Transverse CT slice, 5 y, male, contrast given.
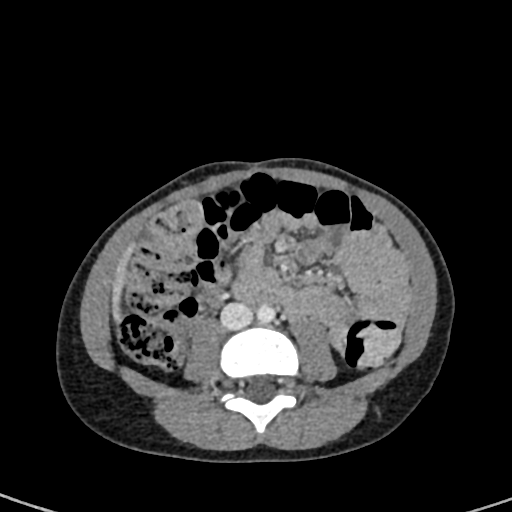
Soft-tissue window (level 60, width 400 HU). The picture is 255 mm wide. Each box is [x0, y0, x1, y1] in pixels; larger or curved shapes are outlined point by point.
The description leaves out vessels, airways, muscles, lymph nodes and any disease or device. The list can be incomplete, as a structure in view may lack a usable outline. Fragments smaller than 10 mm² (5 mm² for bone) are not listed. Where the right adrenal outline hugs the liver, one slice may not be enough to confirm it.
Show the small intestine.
Outline 253,173 347,190 368,206 373,213 372,233 375,236 388,235 402,254 407,268 411,300 403,327 390,317 358,317 348,324 340,352 332,344 327,328 320,323 293,322 283,310 273,305 262,304 254,309 237,301 231,285 238,270 238,254 244,246 254,244 248,237 237,239 228,250 221,249 231,272 231,278 219,297 223,305 216,309 200,302 193,293 190,271 198,263 196,236 206,224 200,199 with a hole 280,227 307,229 308,238 295,249 294,256 299,263 308,265 321,253 331,253 336,258 343,276 359,297 355,308 326,285 292,287 274,268 264,265 264,247; 54.5 cm².
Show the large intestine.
Outline 186,199 194,199 200,204 204,218 203,226 194,237 196,263 189,269 191,293 198,301 198,310 185,361 179,369 167,373 158,365 141,365 128,357 120,348 115,327 122,322 120,295 131,257 136,246 147,243 152,235 147,221 162,209; [344, 318, 401, 370]; [373, 221, 386, 234]; 32.9 cm².
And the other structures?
Liver: outline 131,242 134,243 134,246 125,267 118,297 118,313 120,318 120,321 118,323 114,319 112,312 116,267 121,256; 1.5 cm²
Gallbladder: [139, 228, 150, 241]
Bones: outline 252,328 265,328 279,332 290,341 298,362 294,374 255,373 233,377 222,369 221,354 224,346 236,334; outline 226,394 232,394 234,398 240,397 257,405 267,404 278,395 292,396 295,398 296,402 291,407 283,407 265,425 264,430 262,432 259,432 253,422 248,417 239,411 232,410 226,407 226,402 222,400 222,398
Skin surface: outline 280,158 303,158 330,164 385,190 412,210 432,235 451,279 453,320 443,363 429,391 410,415 381,439 352,451 311,460 221,463 181,459 129,449 91,430 77,417 62,392 55,354 62,303 89,249 106,228 132,205 193,168 214,162 259,163